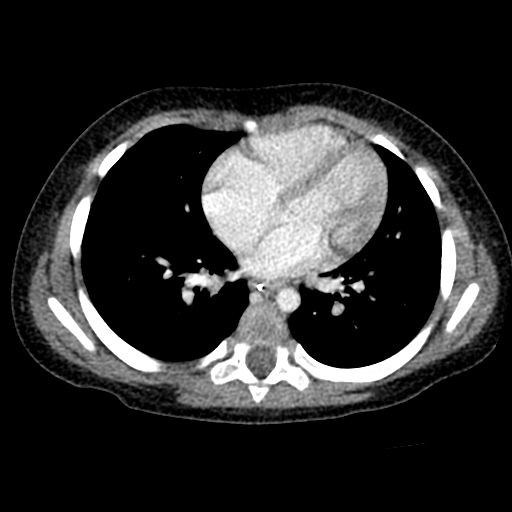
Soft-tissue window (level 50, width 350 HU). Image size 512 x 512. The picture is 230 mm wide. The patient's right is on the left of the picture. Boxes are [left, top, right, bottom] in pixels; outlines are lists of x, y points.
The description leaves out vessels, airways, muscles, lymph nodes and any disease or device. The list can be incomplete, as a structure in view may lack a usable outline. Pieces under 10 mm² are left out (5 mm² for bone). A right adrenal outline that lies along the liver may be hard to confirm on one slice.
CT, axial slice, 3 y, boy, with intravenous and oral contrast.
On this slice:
Right lung: outline 168,126 234,135 234,141 207,167 199,191 199,204 207,226 230,253 234,264 220,272 201,264 189,270 154,254 152,258 162,270 161,278 178,284 180,298 187,307 192,306 202,292 211,297 227,284 240,282 247,292 246,304 233,329 208,352 185,359 152,355 120,336 96,307 83,270 84,235 103,181 131,148 148,134
Heart: outline 307,124 335,126 357,135 373,148 387,175 385,204 375,229 344,261 296,279 271,279 244,268 215,234 202,204 202,186 214,162 236,142 248,136
Spinal canal: [246, 346, 275, 373]
Esophagus: [251, 277, 273, 294]
Left lung: outline 390,157 400,160 415,177 435,218 439,242 435,295 417,330 392,353 361,365 327,363 309,353 292,331 291,320 309,293 330,298 327,313 332,318 346,315 350,304 361,307 364,302 377,303 373,292 375,284 389,280 380,276 380,269 375,265 367,269 359,267 370,259 366,247 379,232 388,208 390,171 387,160 with a hole 398,227 405,231 399,240 383,237 387,230
Bones: outline 50,298 54,298 69,314 78,327 92,343 92,349 86,348 78,338 59,320 48,303 48,300; outline 84,198 89,198 89,209 79,248 74,254 69,243 71,222 77,206; outline 80,291 83,293 106,325 119,338 157,364 157,368 155,370 145,371 131,366 118,357 99,338 87,320 82,309 80,302; [98, 144, 125, 175]; [202, 341, 226, 365]; outline 242,343 248,346 245,354 245,365 258,381 263,381 275,367 277,349 279,347 287,350 288,364 299,368 305,374 308,380 307,385 299,389 287,380 281,379 272,383 265,394 256,401 250,390 250,384 238,378 230,379 223,383 215,383 212,379 212,369 217,364 229,360 234,355 235,346; [248, 123, 254, 129]; outline 427,328 429,328 429,332 420,348 405,363 387,375 372,381 352,382 323,379 315,376 303,367 296,361 294,356 298,344 311,358 326,366 340,369 362,368 376,364 395,355; outline 377,135 383,136 393,144 402,157 383,145 375,142 373,138; [416, 168, 440, 206]; [441, 230, 456, 297]; outline 473,283 476,284 478,287 478,291 474,300 455,326 450,331 448,331 447,324 457,307 461,297 467,288
Skin surface: outline 300,82 344,84 401,106 440,134 470,168 510,234 510,302 488,354 473,367 396,405 332,419 261,425 216,423 147,413 105,393 67,383 39,365 24,347 14,324 11,309 13,265 20,234 34,200 76,138 106,111 147,90 176,85 266,86